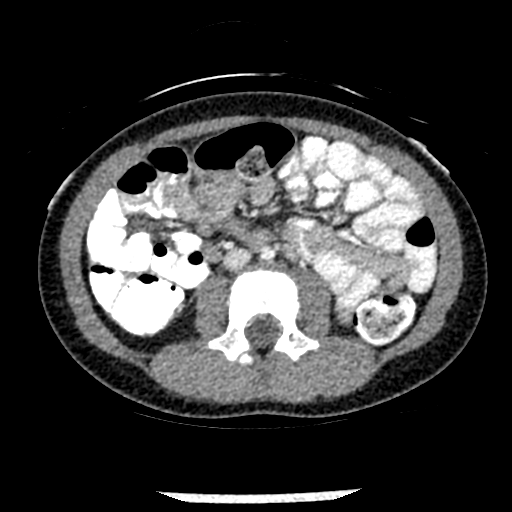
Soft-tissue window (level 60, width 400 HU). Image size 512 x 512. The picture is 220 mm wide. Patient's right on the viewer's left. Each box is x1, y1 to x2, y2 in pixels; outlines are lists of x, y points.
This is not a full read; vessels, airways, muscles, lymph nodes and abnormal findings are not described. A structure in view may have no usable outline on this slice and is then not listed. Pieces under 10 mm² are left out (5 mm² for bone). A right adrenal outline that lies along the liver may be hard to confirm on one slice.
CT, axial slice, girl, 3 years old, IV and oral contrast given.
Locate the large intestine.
Outline [90, 262, 131, 274, 143, 271, 156, 274, 186, 292, 183, 306, 176, 317, 152, 337, 132, 334, 112, 320, 96, 301, 88, 279]; outline [257, 120, 278, 122, 295, 132, 297, 144, 280, 166, 254, 183, 229, 176, 206, 182, 194, 179, 191, 153, 197, 142, 223, 128]; outline [400, 291, 408, 292, 414, 298, 416, 311, 412, 324, 402, 335, 390, 343, 381, 346, 370, 345, 352, 327, 351, 319, 354, 309, 369, 297].
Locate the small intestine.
Outline [307, 135, 329, 141, 352, 142, 397, 174, 405, 176, 412, 184, 437, 233, 437, 270, 431, 287, 425, 293, 417, 296, 409, 290, 396, 289, 369, 295, 355, 305, 348, 324, 341, 326, 334, 318, 335, 296, 328, 282, 309, 265, 288, 260, 278, 240, 257, 251, 251, 251, 234, 240, 225, 241, 221, 245, 220, 258, 194, 288, 183, 287, 150, 270, 130, 272, 87, 258, 86, 233, 97, 204, 120, 174, 154, 147, 166, 143, 186, 146, 190, 176, 198, 184, 231, 178, 255, 185, 280, 168].
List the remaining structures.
- Bones: outline [256, 270, 280, 272, 293, 281, 299, 304, 295, 325, 305, 336, 318, 343, 316, 348, 306, 350, 295, 360, 285, 352, 276, 350, 275, 345, 283, 327, 269, 312, 252, 316, 243, 330, 249, 345, 245, 352, 251, 359, 249, 362, 242, 363, 238, 358, 232, 361, 221, 350, 208, 346, 211, 340, 221, 336, 228, 327, 228, 303, 234, 282, 243, 273]
- Skin surface: outline [253, 89, 320, 96, 349, 104, 379, 118, 423, 144, 447, 170, 469, 204, 485, 251, 487, 283, 483, 308, 473, 333, 458, 355, 439, 373, 414, 389, 383, 403, 331, 417, 188, 418, 150, 409, 112, 391, 70, 355, 54, 332, 40, 296, 38, 253, 50, 202, 64, 180, 105, 141, 156, 110, 199, 96]